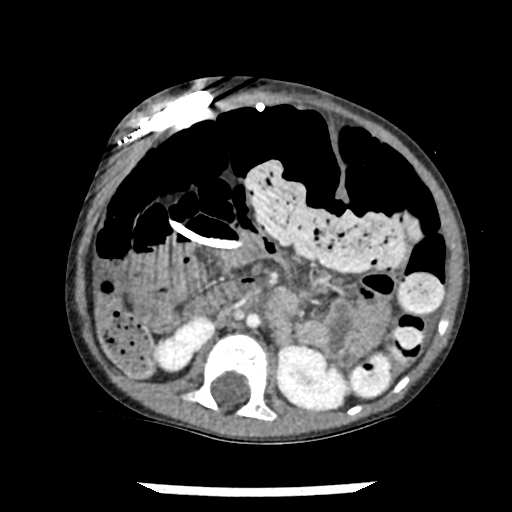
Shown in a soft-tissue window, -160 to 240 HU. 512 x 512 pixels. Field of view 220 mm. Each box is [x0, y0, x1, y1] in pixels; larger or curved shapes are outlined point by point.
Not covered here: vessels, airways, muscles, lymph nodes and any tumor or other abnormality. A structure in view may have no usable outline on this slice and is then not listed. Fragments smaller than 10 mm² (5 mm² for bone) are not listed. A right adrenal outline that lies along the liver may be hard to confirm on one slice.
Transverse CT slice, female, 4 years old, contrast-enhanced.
Structures:
[{"structure": "large intestine", "location": ["outline 151,146 159,157 161,182 156,197 133,220 122,298 130,313 151,334 154,371 144,379 134,379 111,363 96,336 91,250 112,189", "outline 276,103 319,110 329,125 337,158 343,165 367,164 374,159 381,143 389,142 416,168 437,202 446,238 446,284 441,304 422,354 375,399 353,394 346,373 377,348 394,328 400,312 396,299 398,275 388,270 357,275 339,273 287,250 257,226 246,188 232,174 227,147 215,115 241,105 262,111 265,106"]},
{"structure": "small intestine", "location": ["outline 205,118 212,118 220,132 229,171 243,186 253,223 287,254 293,274 289,278 287,272 270,258 256,259 211,279 195,292 200,294 243,274 259,276 261,282 245,296 222,306 212,316 192,317 171,333 154,334 124,299 124,279 134,241 134,223 162,190 163,168 157,143 166,135", "outline 374,272 390,272 397,276 394,293 397,314 384,338 345,372 317,347 301,343 276,345 263,307 269,292 277,284 298,295 294,320 319,323 326,318 330,300 341,287", "[335, 122, 380, 164]"]},
{"structure": "right kidney", "location": ["outline 193,319 205,319 210,321 214,325 213,334 192,354 183,367 175,371 163,369 156,361 156,350 180,327"]},
{"structure": "spinal canal", "location": ["[211, 371, 251, 410]"]},
{"structure": "left kidney", "location": ["outline 287,345 316,349 326,360 335,365 350,389 345,401 339,407 322,411 312,410 294,404 283,395 277,382 278,352"]},
{"structure": "bones", "location": ["outline 235,335 251,338 265,354 266,376 262,399 265,406 275,415 270,420 238,413 250,400 251,388 248,378 234,369 225,370 210,382 209,391 216,404 216,409 188,398 189,394 193,397 194,393 203,386 205,365 216,344 220,340", "[348, 406, 360, 414]", "[394, 377, 408, 392]", "[439, 321, 447, 333]"]},
{"structure": "skin surface", "location": ["outline 208,78 278,80 308,86 347,100 400,130 429,160 447,188 461,220 467,247 465,308 455,339 437,371 421,391 392,416 348,433 306,442 254,444 223,441 157,423 136,413 113,398 84,364 68,324 66,265 78,217 104,151 118,125 143,101 172,86"]}]